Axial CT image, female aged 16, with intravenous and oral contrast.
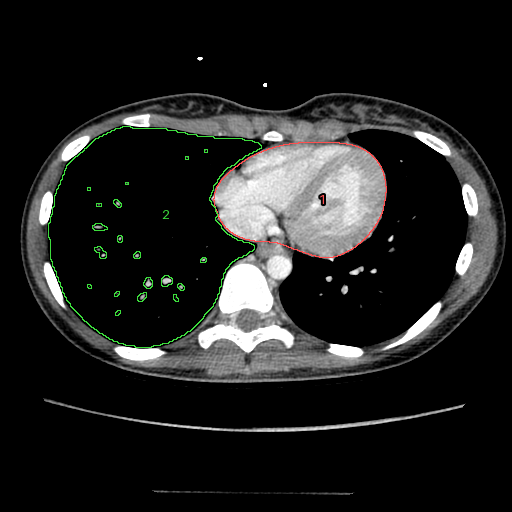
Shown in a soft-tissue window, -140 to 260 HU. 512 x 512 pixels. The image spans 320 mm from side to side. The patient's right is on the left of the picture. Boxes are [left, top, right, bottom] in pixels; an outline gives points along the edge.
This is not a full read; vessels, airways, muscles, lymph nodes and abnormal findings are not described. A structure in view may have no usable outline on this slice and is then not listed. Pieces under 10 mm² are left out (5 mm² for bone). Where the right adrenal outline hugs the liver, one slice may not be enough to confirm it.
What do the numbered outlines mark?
1: heart
2: right lung
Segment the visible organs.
- Right lung: outline 122,126 166,128 215,138 242,138 261,145 223,172 209,198 221,227 238,240 253,244 254,249 233,261 225,270 213,306 190,331 168,343 151,347 118,343 84,321 66,300 50,259 48,223 54,195 66,165 95,138 with a hole 96,223 107,228 95,230 92,226 with a hole 98,246 106,253 104,258 94,249 with a hole 165,275 172,282 163,286 161,279 with a hole 147,277 152,281 149,288 143,284
- Right breast: [123, 94, 229, 116]
- Heart: outline 298,142 339,142 358,146 369,152 383,171 386,192 377,223 360,243 340,255 319,257 276,242 244,239 225,228 215,209 216,186 230,170 258,152
- Vertebral canal: [236, 309, 260, 330]
- Esophagus: [256, 243, 275, 257]
- Left lung: outline 365,130 394,132 414,138 443,157 461,192 465,235 444,291 408,327 374,343 349,345 323,339 303,329 286,310 280,289 294,271 296,254 332,262 370,239 382,221 388,199 386,172 369,149 351,138 355,132 with a hole 391,233 395,237 388,244 385,239 with a hole 388,245 393,245 398,250 389,254 387,252 with a hole 358,265 364,265 366,270 350,276 347,272 with a hole 344,282 350,290 341,297 339,288
- Left breast: outline 327,94 360,95 419,109 455,129 463,137 465,148 460,150 442,137 424,131 377,123 331,121 308,114 307,104 314,98
- Bone: [39, 192, 52, 224]; outline 46,263 50,265 61,292 63,302 62,306 54,297 46,280 44,274 44,265; outline 82,136 89,137 86,144 69,159 62,159 61,155 65,147 69,143; [115, 347, 163, 360]; [123, 114, 149, 126]; outline 218,324 232,324 246,333 259,327 265,327 273,324 286,330 293,337 293,339 292,343 288,347 281,339 270,338 259,342 249,352 244,351 235,342 227,338 215,339 207,347 203,347 200,344 198,338 200,333; [219, 263, 273, 316]; [264, 131, 282, 141]; [329, 344, 362, 358]; outline 437,303 440,304 440,308 437,315 423,330 403,343 392,347 387,347 390,344 402,338 408,330; outline 415,132 424,132 441,140 448,147 450,153 446,155 437,151 419,139 414,133; [456, 244, 472, 274]; [462, 184, 478, 215]
- Body surface (skin): outline 191,92 219,96 266,110 290,108 328,93 356,93 401,102 443,120 479,154 493,177 503,205 505,246 501,265 490,288 465,319 428,352 399,367 365,375 297,382 199,383 130,373 92,358 51,323 28,285 20,251 20,226 26,197 50,153 83,123 125,104